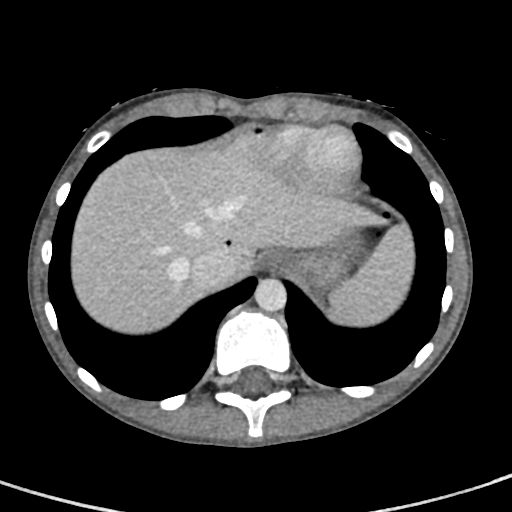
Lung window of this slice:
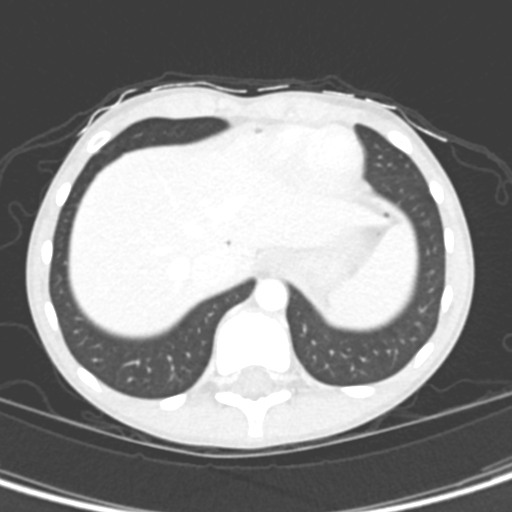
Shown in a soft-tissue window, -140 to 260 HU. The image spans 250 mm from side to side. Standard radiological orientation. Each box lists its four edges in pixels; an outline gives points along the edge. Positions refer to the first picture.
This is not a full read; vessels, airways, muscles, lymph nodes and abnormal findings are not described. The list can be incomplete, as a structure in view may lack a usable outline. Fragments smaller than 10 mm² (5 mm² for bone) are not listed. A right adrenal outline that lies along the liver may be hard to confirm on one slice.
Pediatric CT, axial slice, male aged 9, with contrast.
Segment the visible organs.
Right lung at outline (153, 116) (216, 116) (225, 119) (229, 127) (194, 143) (128, 151) (93, 178) (77, 208) (69, 240) (69, 283) (77, 305) (100, 328) (120, 336) (142, 338) (167, 330) (199, 302) (249, 278) (254, 279) (255, 286) (244, 301) (234, 305) (220, 319) (213, 336) (213, 350) (201, 376) (182, 393) (162, 399) (142, 399) (109, 387) (72, 356) (50, 300) (48, 275) (56, 221) (76, 177) (88, 159) (119, 132) (134, 122); about 39.5 cm² on this slice. The liver is at outline (248, 134) (256, 135) (253, 158) (257, 168) (278, 186) (300, 194) (353, 204) (387, 223) (356, 225) (325, 245) (260, 246) (254, 256) (255, 268) (243, 277) (239, 276) (238, 264) (230, 252) (225, 249) (204, 251) (193, 260) (190, 269) (191, 282) (204, 294) (168, 323) (148, 331) (128, 332) (95, 318) (82, 303) (74, 285) (73, 243) (80, 211) (96, 181) (116, 162) (135, 153) (209, 151); about 75.2 cm² on this slice. Spinal canal at left=237, top=365, right=269, bottom=397. Heart at outline (284, 123) (313, 129) (340, 125) (351, 132) (359, 149) (360, 165) (355, 185) (346, 196) (330, 198) (296, 191) (278, 183) (259, 168) (255, 155) (259, 137) (266, 129); about 15.2 cm² on this slice. The esophagus is at left=257, top=249, right=281, bottom=270; about 1.0 cm² on this slice. The stomach is at outline (358, 226) (363, 227) (367, 234) (368, 256) (350, 276) (332, 289) (316, 294) (300, 279) (285, 273) (280, 268) (283, 256) (277, 248) (278, 246) (302, 249) (323, 247) (334, 243); about 8.3 cm² on this slice. Left lung at outline (356, 124) (368, 126) (384, 136) (404, 152) (423, 175) (443, 226) (445, 284) (435, 330) (402, 369) (374, 383) (339, 386) (315, 379) (294, 354) (286, 320) (287, 283) (299, 290) (332, 326) (368, 330) (385, 324) (405, 306) (412, 293) (418, 264) (416, 238) (408, 218) (395, 205) (377, 195) (363, 178) (364, 153) (354, 132); about 36.8 cm² on this slice. Spleen at outline (401, 223) (409, 228) (414, 247) (411, 280) (402, 303) (384, 320) (372, 325) (351, 326) (331, 320) (326, 315) (330, 306) (327, 295) (357, 272) (385, 233) (392, 226); about 12.8 cm² on this slice. Skeleton at left=41, top=241, right=51, bottom=263; left=45, top=302, right=56, bottom=329; left=56, top=183, right=69, bottom=205; left=78, top=368, right=100, bottom=391; left=87, top=131, right=109, bottom=152; left=161, top=395, right=185, bottom=410; outline (243, 311) (260, 313) (279, 324) (288, 344) (289, 364) (286, 369) (278, 371) (260, 364) (250, 364) (227, 374) (219, 372) (216, 360) (220, 330) (226, 322); outline (283, 390) (289, 392) (290, 396) (282, 402) (271, 405) (265, 411) (261, 423) (261, 435) (257, 436) (251, 436) (248, 433) (250, 425) (247, 416) (240, 408) (237, 406) (223, 403) (216, 398) (216, 394) (231, 392) (237, 394) (244, 399) (256, 401) (260, 398) (268, 396) (271, 393); left=342, top=386, right=373, bottom=397; left=389, top=132, right=411, bottom=152; left=414, top=343, right=433, bottom=367; left=430, top=181, right=443, bottom=202; left=442, top=286, right=452, bottom=311; left=445, top=228, right=453, bottom=251. Outer skin contour: outline (167, 88) (202, 88) (244, 97) (282, 92) (343, 94) (382, 106) (421, 140) (447, 179) (461, 211) (471, 251) (472, 282) (465, 318) (455, 340) (435, 369) (407, 396) (378, 415) (335, 433) (260, 447) (229, 447) (175, 441) (134, 427) (91, 401) (62, 372) (42, 338) (30, 303) (28, 258) (38, 217) (56, 177) (87, 128) (117, 104).